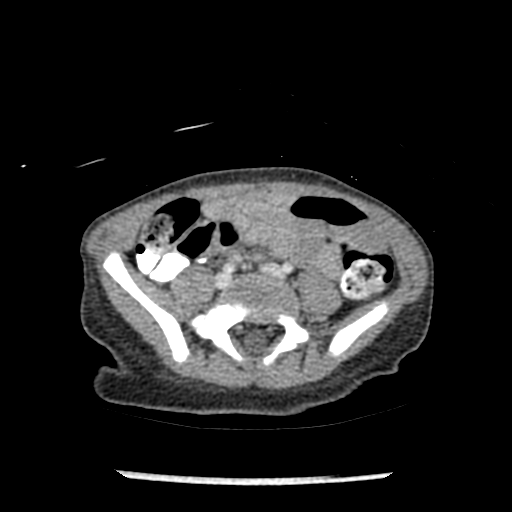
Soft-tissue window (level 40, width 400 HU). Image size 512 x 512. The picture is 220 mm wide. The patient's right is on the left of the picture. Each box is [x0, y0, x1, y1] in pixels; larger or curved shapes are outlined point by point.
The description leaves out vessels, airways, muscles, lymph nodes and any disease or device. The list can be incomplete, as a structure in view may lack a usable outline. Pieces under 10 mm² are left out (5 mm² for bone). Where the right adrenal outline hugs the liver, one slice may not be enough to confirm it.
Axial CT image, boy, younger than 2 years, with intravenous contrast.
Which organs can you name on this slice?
Large intestine and small intestine.
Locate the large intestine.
Outline 181,194 197,198 202,205 202,214 200,220 168,250 187,258 189,265 172,279 162,282 139,270 134,248 137,242 142,241 139,236 140,229 148,213 160,203; outline 339,241 346,242 354,248 383,251 391,254 396,262 396,273 392,285 381,295 367,300 351,300 343,297 338,292 342,277.
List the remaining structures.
Small intestine: outline 266,187 315,189 348,196 368,210 388,238 391,249 366,249 338,239 335,245 339,253 340,275 336,280 308,263 296,264 273,253 256,262 230,261 225,257 218,265 211,266 192,263 186,255 173,249 201,221 204,202
Bones: outline 112,253 119,255 124,267 137,287 155,304 173,317 176,325 181,331 188,350 188,354 183,361 179,362 174,359 167,338 155,318 123,288 103,266 108,256; outline 225,304 231,306 237,304 248,311 241,320 230,326 226,331 233,347 241,357 240,360 234,358 215,344 210,338 203,337 198,332 197,327 193,324 193,321 199,316 205,317; outline 281,315 292,318 301,328 307,332 308,336 305,341 298,342 295,347 280,352 271,362 265,364 264,358 273,352 274,349 283,339 286,332 285,326 278,321; outline 382,303 385,304 387,310 379,320 360,333 339,354 335,355 330,351 330,345 334,337 340,330 353,323
Skin surface: outline 264,166 304,168 329,176 384,203 415,229 429,251 433,267 431,315 420,343 389,373 334,402 290,416 188,415 119,405 105,399 97,388 104,356 84,327 80,309 81,245 89,226 107,211 184,178 215,170